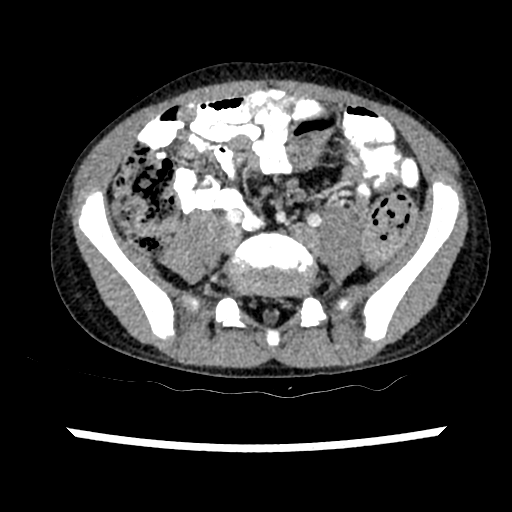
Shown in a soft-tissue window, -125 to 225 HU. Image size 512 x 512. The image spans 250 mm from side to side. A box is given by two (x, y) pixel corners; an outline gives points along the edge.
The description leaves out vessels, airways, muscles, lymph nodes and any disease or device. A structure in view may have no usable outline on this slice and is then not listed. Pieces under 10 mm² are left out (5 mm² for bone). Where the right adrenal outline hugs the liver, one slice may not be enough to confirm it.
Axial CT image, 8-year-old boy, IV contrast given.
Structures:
Small bowel: outline (268, 88) (279, 88) (317, 100) (326, 104) (327, 109) (299, 117) (288, 126) (283, 153) (291, 173) (262, 176) (247, 163) (241, 168) (241, 194) (267, 222) (266, 226) (259, 231) (245, 231) (241, 228) (244, 216) (239, 208) (195, 208) (184, 214) (175, 188) (178, 168) (187, 166) (196, 174) (208, 174) (226, 188) (232, 180) (211, 156) (194, 160) (177, 154) (158, 157) (152, 147) (137, 135) (154, 117) (174, 104); outline (351, 103) (374, 110) (393, 127) (398, 147) (417, 164) (417, 189) (401, 185) (377, 193) (367, 203) (355, 203) (358, 183) (341, 178) (347, 150) (342, 132) (342, 111); area 42.8 cm²
Large bowel: outline (135, 142) (148, 146) (158, 159) (170, 158) (175, 165) (173, 189) (179, 202) (179, 222) (168, 245) (156, 257) (140, 253) (122, 239) (112, 212) (112, 182); (286, 112)-(337, 171); outline (395, 190) (407, 191) (416, 202) (418, 207) (417, 222) (401, 251) (385, 267) (373, 272) (367, 268) (362, 257) (363, 227) (375, 198); area 27.3 cm²
Bone: outline (95, 193) (99, 193) (103, 199) (109, 229) (122, 253) (169, 299) (173, 311) (173, 331) (170, 335) (160, 337) (154, 333) (130, 285) (80, 228) (79, 219) (82, 208) (88, 197); (216, 298)-(241, 326); (235, 234)-(311, 270); (268, 332)-(278, 344); (301, 298)-(324, 325); outline (436, 183) (448, 186) (457, 196) (458, 207) (453, 227) (408, 286) (393, 311) (385, 334) (379, 339) (369, 338) (365, 334) (365, 306) (370, 297) (412, 258) (421, 245) (432, 216)
Body surface (skin): outline (283, 61) (320, 64) (360, 78) (410, 106) (454, 145) (477, 185) (489, 228) (489, 267) (483, 290) (473, 309) (453, 332) (417, 355) (361, 371) (302, 379) (208, 377) (147, 363) (101, 344) (86, 333) (67, 310) (56, 289) (50, 263) (52, 219) (76, 159) (94, 136) (126, 109) (184, 74) (226, 62)